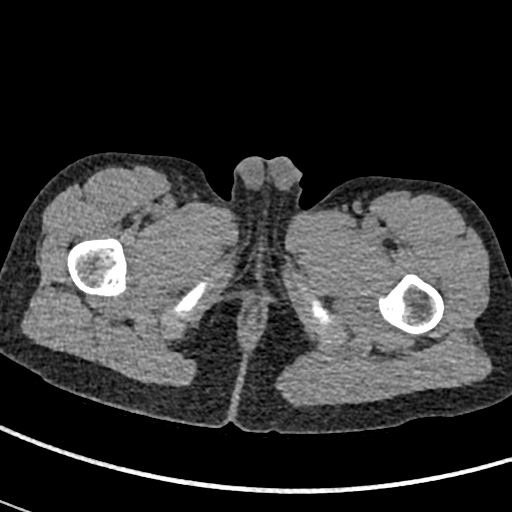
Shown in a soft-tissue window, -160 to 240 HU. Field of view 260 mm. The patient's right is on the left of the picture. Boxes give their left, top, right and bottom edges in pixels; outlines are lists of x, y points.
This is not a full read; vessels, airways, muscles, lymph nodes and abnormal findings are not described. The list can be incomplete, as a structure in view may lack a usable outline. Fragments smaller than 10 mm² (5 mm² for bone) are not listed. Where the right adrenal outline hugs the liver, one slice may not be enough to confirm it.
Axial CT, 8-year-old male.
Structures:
Right proximal femur at outline (100, 238) (119, 240) (123, 249) (126, 261) (127, 285) (119, 295) (99, 296) (84, 292) (74, 284) (69, 275) (67, 255) (70, 249) (80, 242). Left proximal femur: outline (408, 273) (418, 276) (432, 286) (440, 294) (444, 305) (444, 312) (440, 321) (431, 330) (419, 335) (406, 333) (386, 321) (378, 307) (378, 300) (387, 296) (402, 277). The other bones are at left=176, top=283, right=204, bottom=311; left=313, top=302, right=328, bottom=321. The skin surface is at outline (107, 152) (180, 158) (198, 167) (219, 189) (229, 185) (236, 168) (244, 160) (253, 157) (283, 158) (297, 169) (303, 194) (309, 200) (322, 197) (344, 182) (366, 176) (429, 180) (459, 190) (483, 212) (510, 263) (510, 399) (479, 413) (421, 419) (385, 429) (312, 436) (255, 433) (231, 427) (185, 425) (115, 409) (59, 389) (2, 357) (1, 258) (25, 212) (46, 183) (71, 163).